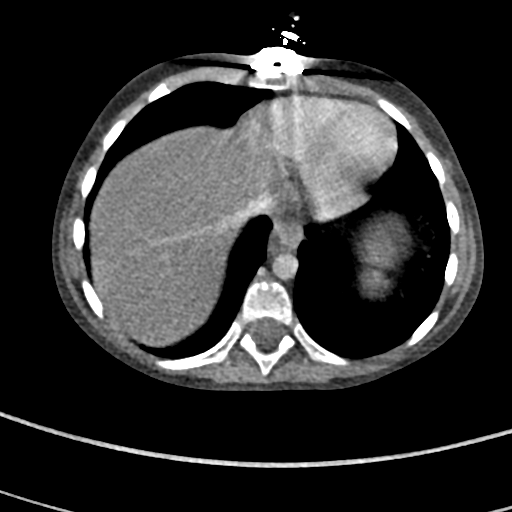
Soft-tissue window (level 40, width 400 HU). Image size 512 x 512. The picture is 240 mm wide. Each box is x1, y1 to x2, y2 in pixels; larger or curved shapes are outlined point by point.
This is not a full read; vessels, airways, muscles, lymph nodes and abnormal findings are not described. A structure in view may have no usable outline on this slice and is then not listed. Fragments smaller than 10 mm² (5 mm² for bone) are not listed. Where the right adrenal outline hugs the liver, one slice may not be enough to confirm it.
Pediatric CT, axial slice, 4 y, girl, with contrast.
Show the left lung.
Outline [400, 127, 407, 131, 427, 161, 443, 201, 449, 229, 443, 282, 431, 310, 408, 337, 379, 353, 347, 357, 321, 345, 306, 330, 296, 312, 294, 289, 300, 267, 299, 250, 310, 240, 307, 228, 315, 226, 324, 240, 338, 252, 340, 261, 336, 272, 328, 280, 324, 275, 320, 277, 320, 291, 336, 302, 356, 300, 363, 306, 380, 306, 389, 312, 392, 306, 403, 304, 411, 293, 411, 286, 422, 285, 427, 277, 426, 267, 434, 255, 435, 230, 423, 213, 375, 199, 378, 183, 394, 167, 400, 147].
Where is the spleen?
At x1=357 y1=266 x2=395 y2=301.
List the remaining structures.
- Spinal canal: x1=252 y1=318 x2=281 y2=348
- Right lung: outline [199, 82, 266, 90, 268, 94, 242, 111, 225, 127, 196, 123, 167, 131, 141, 143, 121, 156, 96, 188, 98, 172, 108, 151, 133, 119, 149, 104, 183, 86]; outline [262, 218, 269, 223, 264, 257, 245, 287, 239, 307, 225, 332, 210, 347, 192, 355, 170, 357, 158, 353, 157, 351, 160, 350, 180, 346, 192, 338, 197, 339, 200, 333, 208, 336, 211, 331, 208, 327, 210, 323, 216, 319, 219, 322, 222, 319, 219, 308, 232, 298, 238, 287, 237, 281, 240, 276, 240, 268, 237, 264, 243, 256, 237, 256, 234, 252, 242, 239, 250, 236, 249, 240, 252, 241, 256, 237, 256, 231, 263, 225, 258, 222]
- Heart: outline [288, 96, 351, 100, 379, 110, 389, 118, 396, 133, 397, 148, 389, 166, 368, 183, 337, 190, 311, 189, 277, 171, 245, 142, 242, 117, 262, 101]
- Esophagus: x1=275 y1=225 x2=299 y2=246
- Liver: outline [238, 122, 244, 144, 293, 183, 299, 198, 289, 209, 253, 213, 241, 223, 227, 250, 211, 309, 196, 329, 163, 345, 139, 341, 111, 321, 94, 280, 91, 215, 98, 194, 107, 177, 121, 162, 152, 142, 190, 128, 227, 129]; outline [378, 209, 388, 209, 401, 213, 411, 226, 415, 241, 414, 253, 408, 266, 401, 272, 358, 263, 354, 258, 352, 232, 367, 214]
- Skeleton: x1=73 y1=219 x2=84 y2=248; x1=81 y1=168 x2=95 y2=196; x1=83 y1=281 x2=102 y2=316; x1=103 y1=120 x2=125 y2=149; x1=149 y1=83 x2=169 y2=100; outline [234, 322, 236, 322, 239, 325, 240, 330, 227, 353, 221, 360, 183, 369, 166, 368, 158, 363, 189, 358, 209, 350, 227, 334]; outline [246, 334, 249, 335, 255, 344, 255, 350, 258, 353, 265, 356, 276, 352, 279, 349, 280, 342, 285, 336, 288, 336, 293, 341, 293, 344, 276, 360, 269, 370, 264, 374, 256, 359, 240, 343]; x1=243 y1=282 x2=290 y2=323; x1=248 y1=74 x2=290 y2=89; outline [298, 324, 300, 325, 302, 330, 318, 346, 340, 358, 345, 363, 335, 364, 314, 358, 302, 344, 295, 333, 295, 328]; outline [379, 100, 383, 100, 397, 109, 407, 120, 410, 126, 409, 128, 385, 111, 381, 107]; x1=409 y1=312 x2=437 y2=344; x1=427 y1=152 x2=444 y2=183; x1=445 y1=254 x2=457 y2=284; x1=447 y1=202 x2=459 y2=232
- Outer skin contour: outline [273, 47, 291, 48, 319, 60, 356, 62, 373, 67, 402, 83, 428, 107, 444, 130, 475, 201, 483, 243, 479, 291, 462, 323, 441, 345, 397, 370, 360, 385, 335, 390, 271, 392, 208, 391, 173, 385, 146, 375, 111, 355, 84, 332, 67, 310, 58, 291, 52, 264, 52, 230, 60, 191, 93, 123, 114, 95, 137, 75, 181, 56, 202, 53, 243, 56]